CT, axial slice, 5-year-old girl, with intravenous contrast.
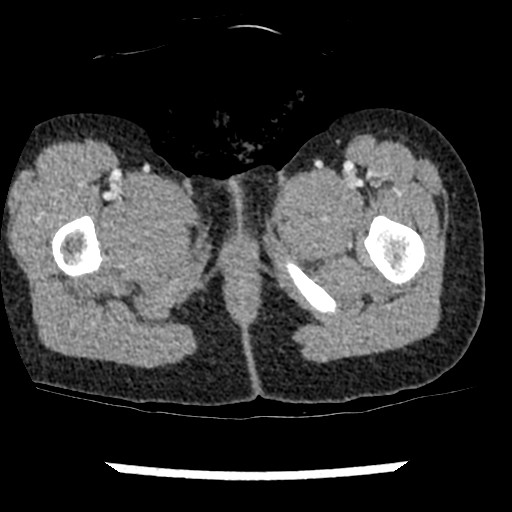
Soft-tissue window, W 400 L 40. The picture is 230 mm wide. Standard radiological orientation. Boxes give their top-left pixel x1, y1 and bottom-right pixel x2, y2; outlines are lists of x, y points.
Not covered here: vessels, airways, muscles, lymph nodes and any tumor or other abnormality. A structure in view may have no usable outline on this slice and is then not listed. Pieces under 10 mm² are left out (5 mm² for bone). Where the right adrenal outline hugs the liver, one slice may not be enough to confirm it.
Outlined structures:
| Structure | Location |
|---|---|
| Left proximal femur | outline [379, 215, 411, 228, 423, 242, 423, 261, 414, 275, 403, 283, 394, 283, 387, 278, 372, 261, 365, 248, 364, 243, 372, 221] |
| Other bones | x1=52 y1=215 x2=102 y2=275; outline [289, 263, 295, 265, 307, 277, 327, 293, 335, 303, 333, 311, 321, 311, 314, 307, 307, 300, 295, 284, 293, 278, 288, 271, 287, 265] |
| Skin surface | outline [369, 108, 401, 110, 433, 126, 461, 159, 475, 190, 483, 237, 483, 310, 471, 342, 446, 372, 430, 383, 408, 391, 311, 408, 270, 401, 217, 407, 131, 402, 54, 387, 39, 381, 30, 372, 1, 302, 0, 239, 4, 213, 1, 208, 26, 145, 40, 125, 66, 114, 117, 116, 145, 129, 153, 151, 175, 171, 187, 177, 202, 174, 227, 178, 260, 165, 270, 164, 279, 170, 306, 141, 331, 122, 347, 113] |